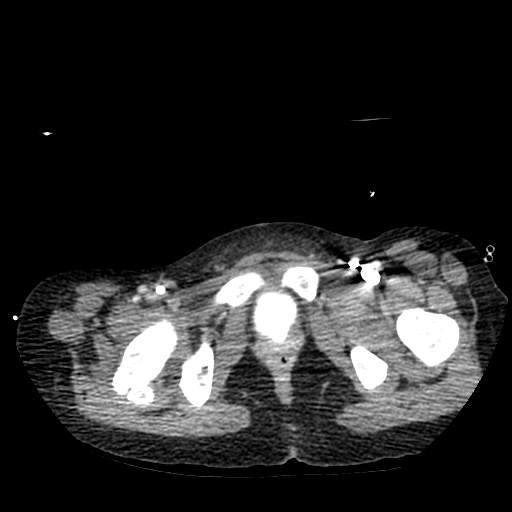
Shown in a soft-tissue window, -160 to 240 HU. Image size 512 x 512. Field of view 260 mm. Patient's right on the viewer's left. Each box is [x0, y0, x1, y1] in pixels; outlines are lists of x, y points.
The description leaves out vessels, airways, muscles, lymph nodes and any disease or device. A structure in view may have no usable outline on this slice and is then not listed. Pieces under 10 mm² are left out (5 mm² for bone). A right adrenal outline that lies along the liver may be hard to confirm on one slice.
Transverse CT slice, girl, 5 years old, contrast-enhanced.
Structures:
[{"structure": "bladder", "location": ["outline 269,287 276,288 290,295 295,302 297,309 296,320 288,337 284,341 278,343 266,339 254,328 254,305 259,295"]},
{"structure": "rectum", "location": ["outline 279,348 291,352 294,356 293,362 288,369 278,369 274,367 270,362 271,355 274,351"]},
{"structure": "uterus with cervix", "location": ["[271, 341, 293, 349]"]},
{"structure": "upper right femur", "location": ["outline 162,319 173,324 178,341 153,382 152,399 146,403 135,402 121,396 114,389 112,381 129,344 138,335"]},
{"structure": "upper left femur", "location": ["outline 413,308 447,316 457,326 458,337 455,346 450,354 439,363 430,365 424,362 403,341 398,333 397,321 399,316 404,311"]},
{"structure": "remaining bones", "location": ["outline 204,343 211,349 213,354 214,366 212,371 212,388 210,391 210,396 198,408 196,405 193,405 184,395 179,383 182,377 182,366 189,357 194,355 200,349", "outline 251,272 255,273 261,278 261,283 250,293 242,303 236,306 232,306 227,302 221,303 217,301 218,293 222,287 232,278", "outline 296,266 310,267 317,275 315,296 311,300 308,300 301,296 291,286 285,283 283,284 282,282 284,274 287,270 290,267", "outline 357,346 363,346 369,352 385,362 387,365 385,378 379,385 371,389 368,389 362,385 356,374 354,365 351,360 351,351"]},
{"structure": "body surface (skin)", "location": ["outline 262,222 300,222 359,238 406,226 421,226 459,236 483,255 503,293 505,310 483,372 451,420 418,451 345,467 314,467 300,463 247,469 161,465 113,455 79,439 42,396 20,354 16,326 22,305 32,290 43,280 70,270 144,269 166,264 221,234"]}]